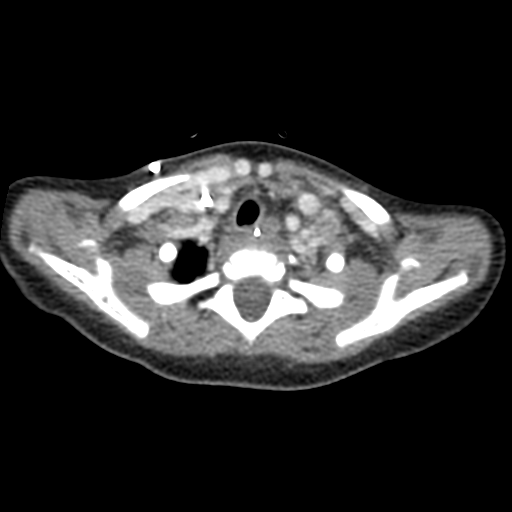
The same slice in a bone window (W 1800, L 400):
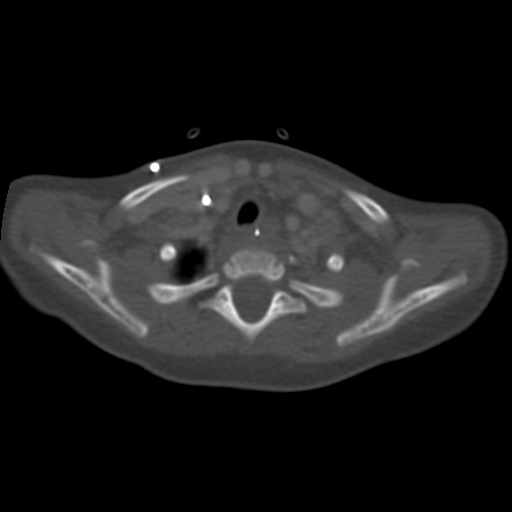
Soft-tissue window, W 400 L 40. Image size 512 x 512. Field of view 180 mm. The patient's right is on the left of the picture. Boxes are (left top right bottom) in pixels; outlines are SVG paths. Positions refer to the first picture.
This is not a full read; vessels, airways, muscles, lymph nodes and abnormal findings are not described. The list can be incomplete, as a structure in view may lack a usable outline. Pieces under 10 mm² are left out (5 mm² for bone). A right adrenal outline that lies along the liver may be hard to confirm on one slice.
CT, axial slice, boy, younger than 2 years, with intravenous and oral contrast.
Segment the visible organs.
| Organ or tissue | Where |
|---|---|
| Right lung | (175 247 204 281) |
| Vertebral canal | outline M249 276L262 278L267 282L271 290V299L266 310L259 318L253 320L245 319L238 312L234 306L233 301V288L235 284Z |
| Esophagus | (246 215 280 242) |
| Bone | outline M40 252L55 256L82 268L93 276L98 273L97 259L100 258L106 261L111 268L110 284L113 293L131 313L147 324L148 331L146 335L143 337L138 336L101 309L83 290L50 266L39 254Z; outline M185 174L190 176L191 182L189 184L187 185L186 181H181L174 185H171L150 196L137 207V210H124L119 204L120 201L128 193L140 186L157 179Z; outline M214 273L218 275V282L215 285L201 289L183 300L171 304L158 303L152 298L148 291V286L150 284L157 282L187 285Z; (159 243 176 261); outline M226 284L231 285L234 305L240 317L247 322H255L264 315L275 290L284 291L293 298L302 300L306 306V310L302 313H288L276 318L252 340H249L216 311L209 307L200 306L202 303L212 299Z; outline M243 249L264 250L273 254L277 261L283 264L284 272L282 276L278 280L272 282L258 274L248 275L236 280L229 278L224 273L223 266L230 260V257L235 252Z; outline M291 280H297L303 283H309L325 288H333L342 294L343 296L341 303L334 307H318L303 294L292 289L290 287Z; (326 253 344 272); outline M462 272L467 279L463 284L411 310L389 329L342 346L337 344L336 336L340 332L359 323L371 314L377 305L382 286L390 276L397 275L398 277L392 296L397 301L414 290L445 281L458 276Z; (344 189 388 224) |
| Body surface (skin) | outline M237 141H264L295 148L402 196L477 207L495 218L510 235V266L478 316L446 340L330 384L284 391L192 384L152 373L98 347L35 306L1 276L0 240L4 212L1 203L20 181L39 175H112L161 158Z |